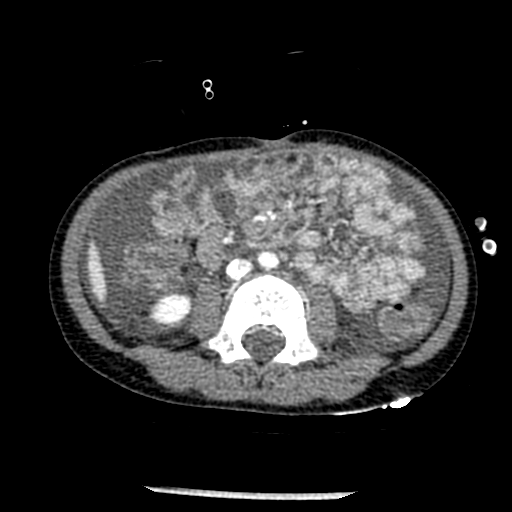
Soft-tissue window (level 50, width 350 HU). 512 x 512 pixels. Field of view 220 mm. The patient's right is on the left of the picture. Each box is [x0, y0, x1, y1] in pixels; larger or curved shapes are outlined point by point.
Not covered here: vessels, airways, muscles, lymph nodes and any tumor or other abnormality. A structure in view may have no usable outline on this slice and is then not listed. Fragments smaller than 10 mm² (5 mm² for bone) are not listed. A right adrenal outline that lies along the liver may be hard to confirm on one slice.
Axial CT image, 3 y, male, IV contrast given.
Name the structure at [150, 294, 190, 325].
Right kidney.
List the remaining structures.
- Liver: [87, 239, 106, 302]
- Small intestine: outline 189,165 195,170 197,182 184,197 186,204 191,208 196,203 200,186 207,184 213,203 226,224 221,242 224,255 215,270 206,268 198,261 198,240 195,237 159,235 151,220 152,195 164,188 176,172; outline 323,153 378,166 391,180 386,189 388,195 395,202 403,201 415,210 426,251 412,257 423,265 425,274 411,285 409,295 350,311 328,283 315,284 295,267 293,256 299,248 297,243 252,248 244,242 242,230 247,223 275,223 294,212 308,209 311,211 308,229 317,231 322,239 322,244 313,251 321,264 330,263 337,270 353,272 358,263 368,262 377,252 399,251 391,241 365,233 356,226 353,209 342,200 341,185 322,193 304,187 279,187 277,189 284,199 281,207 256,209 247,218 236,213 234,196 222,182 224,176 235,184 242,184 254,174 252,168 256,165 266,169 298,165 296,177 300,179 314,172 316,158
- Large intestine: outline 171,236 181,238 188,251 187,261 179,269 180,286 165,295 153,296 144,280 134,288 123,285 121,277 124,269 123,251 125,246 129,242 151,242; [229, 169, 245, 183]; [259, 152, 299, 167]; [377, 298, 431, 341]
- Bones: outline 265,274 272,274 283,280 299,294 307,337 315,348 316,355 296,364 275,361 274,358 285,347 286,338 275,324 264,326 257,323 249,326 240,339 249,357 227,363 217,350 210,347 209,341 220,332 234,293 239,287; [390, 397, 409, 406]
- Skin surface: outline 306,129 346,132 394,152 426,175 475,229 478,244 475,314 459,356 442,378 415,399 392,408 335,416 279,416 166,403 110,381 79,359 56,321 49,294 48,270 59,222 82,188 113,164 161,146 222,136 273,138